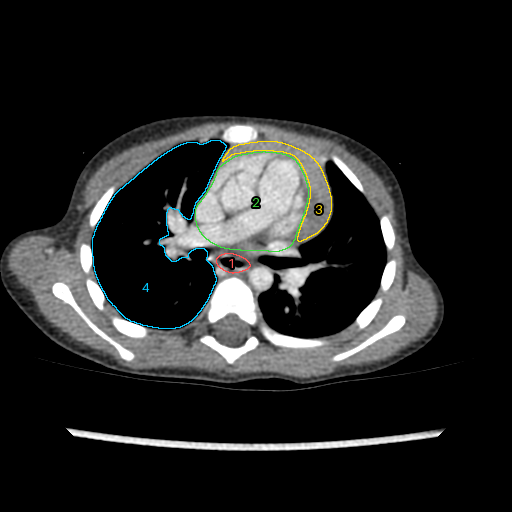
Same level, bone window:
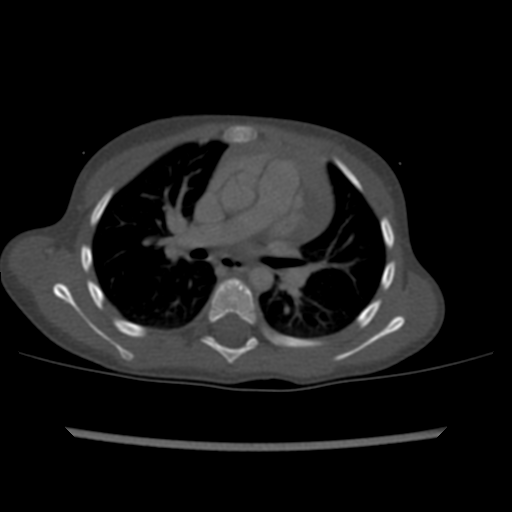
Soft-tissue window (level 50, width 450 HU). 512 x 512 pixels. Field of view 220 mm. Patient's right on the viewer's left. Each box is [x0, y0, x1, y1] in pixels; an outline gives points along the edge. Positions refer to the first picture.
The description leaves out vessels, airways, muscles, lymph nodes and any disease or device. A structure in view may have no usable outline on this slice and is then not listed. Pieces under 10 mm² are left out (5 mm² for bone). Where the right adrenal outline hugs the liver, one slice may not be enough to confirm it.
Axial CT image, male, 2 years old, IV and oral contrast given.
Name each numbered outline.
1: esophagus
2: heart
3: thymus
4: right lung
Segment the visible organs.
The spinal canal is at [217, 316, 244, 343]. The right lung is at outline 210,140 220,140 226,147 207,187 195,203 190,219 177,209 170,207 167,210 168,235 159,243 172,261 187,257 195,248 204,248 206,259 213,267 215,284 197,315 180,327 158,328 130,321 107,299 96,277 92,256 92,237 96,226 114,194 154,160 180,144 202,144; about 28.9 cm² on this slice. Left lung: outline 331,167 349,181 375,215 385,248 385,263 373,296 347,325 318,335 286,333 266,320 260,296 271,289 285,294 293,301 294,315 299,316 302,289 308,279 324,268 346,269 349,265 330,261 328,250 316,261 306,260 305,245 328,227 334,215 335,199 328,174; about 18.2 cm² on this slice. The heart is at outline 262,151 292,157 305,176 308,198 295,239 289,247 279,251 229,249 210,242 196,225 197,204 211,185 219,166 234,156; about 16.8 cm² on this slice. Thymus at outline 257,141 277,141 291,145 309,154 320,166 331,196 331,211 327,222 317,233 301,241 297,240 309,202 310,187 301,164 293,155 282,151 254,150 232,154 222,161 225,154 233,146; about 4.7 cm² on this slice. The esophagus is at [216, 253, 250, 273]. The skeleton is at outline 58,282 61,282 68,287 77,306 98,329 113,341 133,354 133,357 130,360 123,358 116,347 96,333 70,304 60,299 53,293 52,287 55,283; [80, 244, 91, 272]; [86, 279, 103, 309]; [90, 188, 113, 225]; [113, 318, 145, 337]; outline 206,336 212,337 219,344 229,348 240,348 251,337 254,337 257,340 257,344 254,348 243,353 230,363 219,352 201,341 201,339; [208, 277, 255, 323]; [224, 126, 256, 142]; [264, 329, 322, 347]; outline 334,157 340,160 353,173 361,184 361,189 359,189 343,172 335,162; outline 397,315 401,315 405,319 403,325 399,329 381,337 364,348 343,359 334,359 334,357 338,354 357,347 368,338 380,331 394,316; [357, 299, 381, 328]; [381, 216, 394, 248]; [381, 260, 395, 290]. Outer skin contour: outline 184,116 251,116 304,122 343,134 374,152 398,183 411,247 441,297 442,316 432,337 408,357 370,373 315,383 270,380 218,383 121,373 66,350 43,333 1,287 1,248 18,236 55,221 65,210 85,166 111,141 144,124.